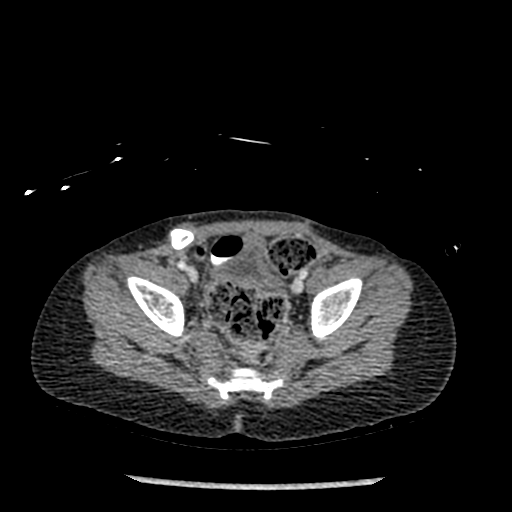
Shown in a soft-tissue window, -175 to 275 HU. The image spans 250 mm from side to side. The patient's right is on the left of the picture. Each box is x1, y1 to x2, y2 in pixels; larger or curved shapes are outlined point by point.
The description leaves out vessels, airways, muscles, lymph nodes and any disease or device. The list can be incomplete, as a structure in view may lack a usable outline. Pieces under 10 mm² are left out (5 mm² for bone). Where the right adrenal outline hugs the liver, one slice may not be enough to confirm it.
CT, axial slice, male, younger than 2 years, with intravenous and oral contrast.
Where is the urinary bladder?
Outline [253, 240, 257, 240, 259, 242, 265, 263, 274, 275, 275, 280, 272, 284, 258, 285, 229, 277, 215, 276, 210, 274, 212, 270, 238, 257].
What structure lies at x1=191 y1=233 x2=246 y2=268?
Small intestine.
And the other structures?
- Large intestine: outline [215, 279, 229, 279, 280, 290, 290, 296, 292, 307, 285, 325, 270, 343, 256, 349, 249, 361, 234, 353, 227, 339, 208, 321, 202, 311, 202, 288, 206, 282]; x1=265 y1=234 x2=319 y2=278
- Rectum: x1=251 y1=345 x2=273 y2=367
- Bones: outline [133, 276, 147, 280, 164, 288, 178, 298, 182, 305, 184, 320, 183, 329, 180, 335, 174, 336, 168, 333, 146, 315, 135, 300, 128, 286, 128, 278]; outline [236, 369, 252, 370, 255, 372, 257, 378, 267, 383, 280, 379, 282, 381, 282, 384, 280, 386, 275, 387, 272, 390, 271, 396, 268, 399, 264, 397, 263, 391, 257, 391, 254, 389, 240, 389, 228, 391, 228, 396, 226, 399, 224, 399, 220, 396, 219, 390, 208, 383, 208, 379, 211, 377, 220, 383, 229, 382, 235, 377, 234, 370]; x1=311 y1=278 x2=361 y2=338
- Skin surface: outline [222, 209, 271, 210, 303, 216, 375, 240, 423, 269, 442, 293, 455, 330, 453, 366, 436, 398, 414, 413, 374, 425, 312, 439, 269, 442, 240, 436, 198, 438, 157, 431, 62, 401, 44, 390, 32, 369, 32, 339, 40, 312, 65, 271, 89, 252, 152, 222]